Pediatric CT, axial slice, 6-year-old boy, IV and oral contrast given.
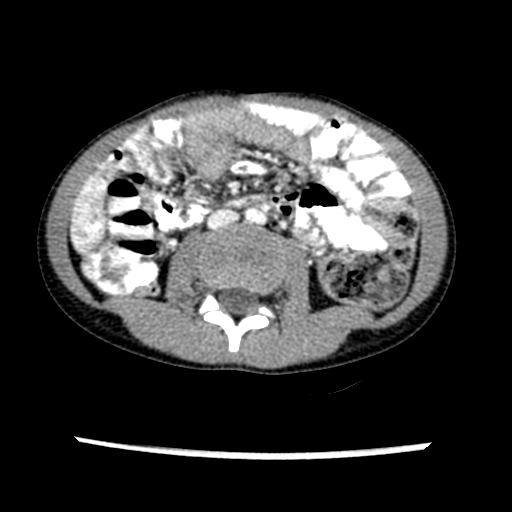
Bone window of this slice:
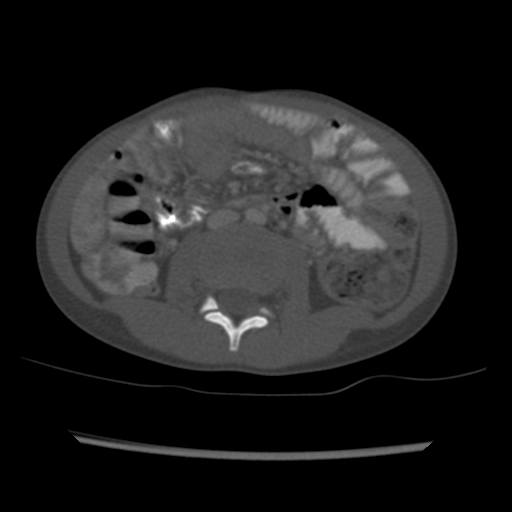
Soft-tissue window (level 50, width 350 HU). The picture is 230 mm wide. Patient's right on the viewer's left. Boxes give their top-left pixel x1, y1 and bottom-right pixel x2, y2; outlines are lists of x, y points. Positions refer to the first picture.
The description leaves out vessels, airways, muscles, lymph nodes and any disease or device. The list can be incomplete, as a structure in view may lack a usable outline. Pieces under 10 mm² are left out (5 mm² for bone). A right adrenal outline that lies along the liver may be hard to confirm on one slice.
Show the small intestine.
Outline [238, 101, 288, 106, 342, 119, 362, 130, 389, 156, 403, 174, 408, 194, 405, 197, 370, 198, 360, 209, 364, 224, 386, 241, 382, 251, 353, 248, 320, 251, 293, 236, 285, 220, 268, 207, 224, 205, 227, 200, 238, 196, 280, 192, 301, 184, 298, 168, 292, 160, 276, 151, 246, 143, 234, 147, 234, 158, 259, 162, 270, 170, 264, 174, 232, 173, 220, 177, 209, 186, 210, 210, 199, 225, 172, 234, 163, 233, 148, 199, 147, 172, 123, 141, 148, 122].
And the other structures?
Large intestine: outline [115, 146, 124, 149, 144, 172, 144, 199, 163, 239, 164, 253, 157, 263, 160, 292, 156, 296, 116, 296, 102, 291, 82, 274, 81, 260, 72, 245, 70, 218, 74, 202, 93, 170]; outline [375, 200, 407, 202, 416, 208, 419, 215, 419, 231, 407, 290, 397, 304, 385, 310, 335, 300, 321, 285, 315, 270, 317, 261, 332, 251, 381, 253, 389, 249, 388, 241, 363, 216, 365, 204]
Bones: outline [209, 295, 216, 301, 218, 309, 227, 315, 235, 326, 237, 326, 243, 319, 248, 316, 259, 314, 259, 309, 262, 307, 267, 309, 271, 314, 266, 316, 268, 323, 264, 327, 249, 329, 245, 331, 240, 338, 237, 350, 230, 351, 228, 337, 224, 329, 217, 324, 205, 320, 204, 314, 200, 312, 200, 308]
Skin surface: outline [208, 88, 297, 90, 327, 96, 388, 126, 423, 156, 447, 196, 454, 221, 456, 247, 453, 272, 445, 294, 430, 318, 415, 333, 381, 353, 352, 363, 308, 372, 266, 375, 190, 369, 148, 359, 95, 337, 62, 311, 44, 283, 37, 253, 40, 214, 54, 181, 72, 157, 107, 128, 172, 96]